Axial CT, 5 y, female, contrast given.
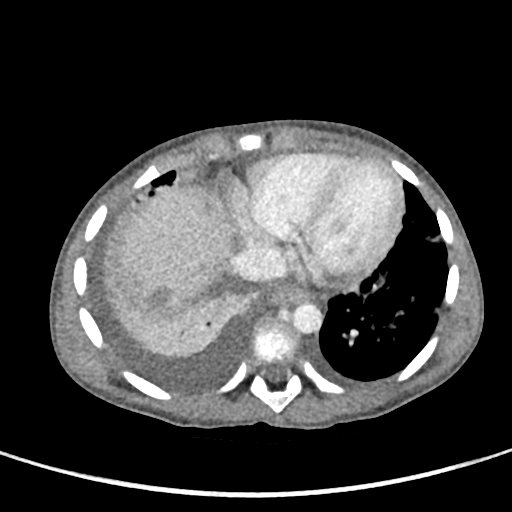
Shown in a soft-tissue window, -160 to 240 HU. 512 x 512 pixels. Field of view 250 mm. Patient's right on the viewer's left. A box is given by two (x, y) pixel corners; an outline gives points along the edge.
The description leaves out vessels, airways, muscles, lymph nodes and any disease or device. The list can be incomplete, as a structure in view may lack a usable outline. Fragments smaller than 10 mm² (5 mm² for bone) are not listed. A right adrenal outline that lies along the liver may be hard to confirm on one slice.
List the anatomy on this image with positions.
[{"structure": "vertebral canal", "location": ["(267, 364)-(286, 382)"]},
{"structure": "left lung", "location": ["outline (405, 183) (419, 193) (437, 221) (438, 231) (434, 234) (428, 229) (423, 240) (445, 247) (445, 290) (431, 310) (436, 317) (435, 326) (411, 359) (383, 377) (357, 379) (333, 367) (322, 351) (320, 331) (331, 309) (330, 301) (341, 303) (344, 297) (354, 294) (363, 305) (369, 296) (392, 287) (388, 271) (382, 272) (379, 266) (404, 229) (407, 209) with a hole (415, 291) (421, 295) (410, 304) (409, 297) with a hole (401, 307) (406, 309) (406, 314) (396, 319) (399, 327) (393, 331) (383, 330) (381, 325) with a hole (351, 327) (356, 327) (360, 335) (350, 349) (339, 333)"], "area": "area 27.8 cm²"},
{"structure": "heart", "location": ["outline (294, 152) (332, 152) (373, 158) (388, 165) (401, 184) (404, 206) (399, 230) (375, 267) (356, 283) (322, 288) (291, 276) (256, 282) (244, 278) (232, 265) (234, 237) (224, 202) (226, 179) (262, 158)"], "area": "area 48.7 cm²"},
{"structure": "esophagus", "location": ["(272, 283)-(300, 307)"], "area": "area 1.4 cm²"},
{"structure": "liver", "location": ["outline (181, 186) (205, 188) (218, 198) (231, 231) (229, 256) (217, 277) (188, 295) (178, 295) (170, 287) (141, 289) (131, 283) (124, 272) (121, 238) (134, 214) (146, 202)"], "area": "area 22.7 cm²"},
{"structure": "bone", "location": ["(74, 259)-(85, 292)", "outline (81, 310) (85, 310) (95, 322) (101, 335) (101, 343) (99, 345) (94, 344) (86, 333) (80, 320)", "(86, 207)-(105, 239)", "outline (126, 373) (134, 374) (153, 384) (165, 392) (167, 394) (167, 398) (161, 399) (153, 397) (141, 391) (126, 378)", "(136, 167)-(158, 186)", "(224, 365)-(245, 390)", "(240, 136)-(259, 149)", "outline (294, 376) (298, 378) (300, 388) (298, 392) (278, 411) (274, 410) (258, 397) (252, 391) (251, 388) (255, 378) (259, 377) (265, 384) (265, 387) (270, 392) (281, 392) (286, 388) (290, 379)", "(256, 332)-(288, 359)", "(305, 364)-(340, 392)", "(393, 161)-(417, 183)", "outline (432, 340) (435, 340) (435, 346) (428, 358) (412, 374) (402, 379) (400, 376) (403, 371)", "(437, 211)-(452, 241)", "(446, 266)-(458, 302)"]},
{"structure": "body surface (skin)", "location": ["outline (279, 119) (332, 121) (373, 132) (405, 151) (437, 183) (461, 223) (481, 280) (483, 322) (479, 338) (467, 359) (444, 382) (384, 415) (316, 430) (266, 425) (221, 429) (181, 427) (123, 409) (84, 389) (61, 365) (52, 343) (49, 322) (50, 290) (56, 262) (64, 240) (83, 207) (122, 167) (162, 142) (207, 128)"]}]